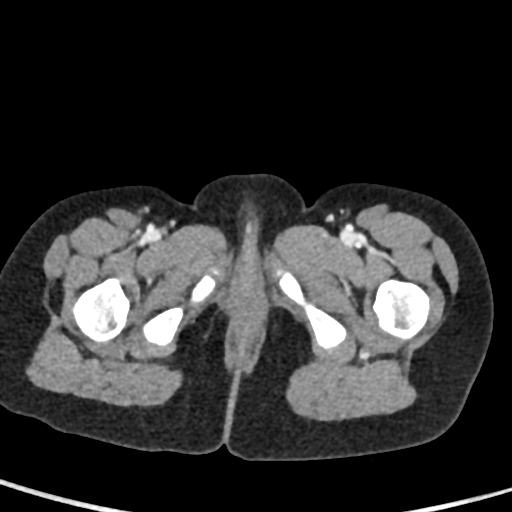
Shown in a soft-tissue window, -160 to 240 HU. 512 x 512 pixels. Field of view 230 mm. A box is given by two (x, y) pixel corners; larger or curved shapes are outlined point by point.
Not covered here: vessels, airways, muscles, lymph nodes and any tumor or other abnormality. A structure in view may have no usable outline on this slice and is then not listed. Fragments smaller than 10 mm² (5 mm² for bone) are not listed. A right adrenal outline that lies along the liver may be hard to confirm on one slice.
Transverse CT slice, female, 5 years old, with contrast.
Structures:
[{"structure": "upper right femur", "location": ["outline (108, 279) (117, 280) (121, 285) (123, 294) (128, 301) (126, 318) (122, 328) (114, 336) (106, 340) (97, 340) (88, 335) (80, 327) (75, 316) (74, 307) (82, 294)"]},
{"structure": "upper left femur", "location": ["outline (387, 281) (413, 284) (419, 287) (429, 300) (425, 322) (420, 330) (411, 337) (405, 338) (394, 335) (380, 326) (374, 310) (374, 304) (378, 288)"]},
{"structure": "remaining bones", "location": ["outline (172, 308) (180, 308) (182, 316) (171, 340) (164, 345) (160, 345) (149, 341) (144, 334) (144, 326) (156, 316)", "(192, 276)-(214, 301)", "outline (285, 273) (290, 274) (294, 278) (299, 286) (303, 301) (306, 304) (322, 311) (343, 327) (345, 330) (345, 336) (338, 344) (329, 348) (325, 348) (318, 343) (305, 307) (291, 298) (280, 285) (280, 280)"]},
{"structure": "body surface (skin)", "location": ["outline (245, 173) (276, 176) (308, 195) (348, 183) (406, 188) (439, 200) (465, 223) (477, 242) (489, 276) (493, 323) (487, 352) (470, 393) (456, 419) (443, 433) (421, 445) (386, 453) (313, 461) (251, 461) (223, 452) (190, 455) (129, 449) (64, 433) (1, 409) (1, 261) (43, 212) (68, 196) (97, 188) (147, 185) (187, 197) (218, 178)"]}]